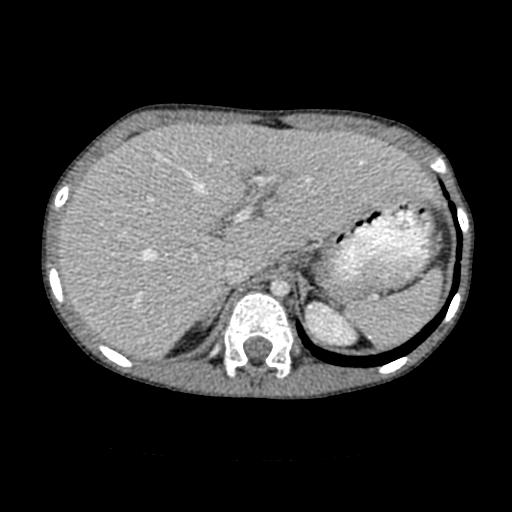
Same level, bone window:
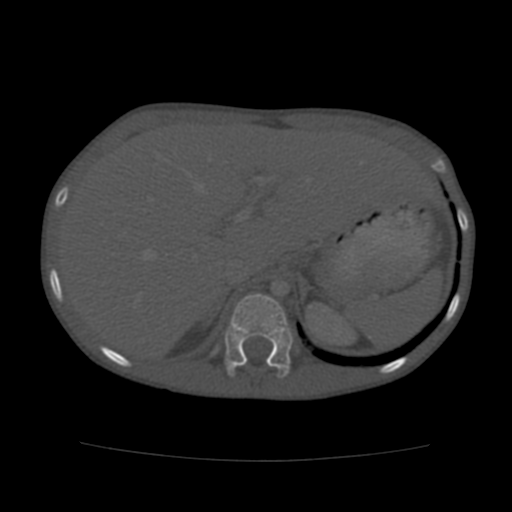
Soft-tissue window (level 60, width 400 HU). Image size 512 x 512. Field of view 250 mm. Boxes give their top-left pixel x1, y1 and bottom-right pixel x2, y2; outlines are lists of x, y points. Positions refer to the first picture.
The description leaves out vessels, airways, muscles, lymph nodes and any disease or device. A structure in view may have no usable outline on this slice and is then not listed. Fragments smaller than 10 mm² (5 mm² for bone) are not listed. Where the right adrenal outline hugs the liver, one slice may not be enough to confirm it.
Transverse CT slice, female aged 8, IV contrast given.
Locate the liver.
Outline [238, 123, 278, 130, 351, 131, 377, 138, 414, 158, 433, 181, 442, 201, 433, 201, 411, 190, 390, 193, 325, 235, 282, 255, 235, 284, 198, 316, 160, 359, 144, 359, 117, 349, 81, 319, 62, 286, 58, 234, 64, 208, 74, 188, 96, 160, 141, 133, 180, 125]; 122.8 cm².
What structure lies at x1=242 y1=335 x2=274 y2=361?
Spinal canal.
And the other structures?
Left lung: outline [442, 312, 443, 316, 441, 320, 422, 341, 404, 355, 392, 359, 386, 363, 379, 365, 338, 365, 336, 363, 325, 361, 317, 357, 313, 353, 313, 350, 315, 348, 319, 348, 333, 354, 339, 354, 341, 356, 377, 356, 379, 354, 383, 354, 399, 348, 408, 342]; 3.2 cm²
Spleen: outline [437, 266, 442, 270, 438, 304, 429, 319, 400, 343, 387, 349, 379, 349, 345, 315, 344, 306, 377, 300, 405, 290, 418, 283]; 9.8 cm²
Stomach: outline [401, 193, 422, 196, 433, 210, 440, 242, 434, 261, 414, 281, 395, 291, 371, 292, 364, 299, 351, 302, 335, 299, 324, 290, 313, 266, 320, 244, 383, 199]; 22.9 cm²
Right adrenal gland: outline [226, 295, 224, 302, 218, 313, 210, 323, 203, 329, 206, 321, 204, 320, 199, 323, 201, 319]
Left adrenal gland: outline [296, 268, 298, 268, 303, 275, 324, 296, 323, 299, 309, 292, 306, 292, 304, 295, 303, 303, 300, 302]; 1.0 cm²
Left kidney: x1=305 y1=301 x2=357 y2=344; 3.6 cm²
Bones: x1=49 y1=269 x2=62 y2=301; x1=55 y1=186 x2=68 y2=206; x1=100 y1=346 x2=131 y2=366; outline [256, 293, 269, 296, 278, 303, 283, 310, 286, 326, 291, 333, 292, 341, 288, 352, 289, 371, 283, 378, 276, 375, 278, 369, 275, 366, 269, 366, 266, 362, 272, 349, 272, 343, 262, 335, 251, 335, 243, 342, 242, 347, 247, 361, 243, 365, 237, 365, 232, 376, 226, 367, 224, 338, 234, 309, 245, 296]; x1=380 y1=358 x2=406 y2=373; x1=431 y1=159 x2=445 y2=171; x1=446 y1=294 x2=460 y2=320; x1=458 y1=209 x2=468 y2=231
Skin surface: outline [171, 102, 251, 109, 355, 110, 405, 124, 435, 144, 451, 166, 472, 225, 465, 298, 455, 322, 438, 344, 413, 368, 389, 381, 313, 399, 213, 397, 182, 393, 126, 378, 90, 358, 58, 319, 44, 288, 41, 246, 46, 206, 67, 166, 105, 128, 137, 108]